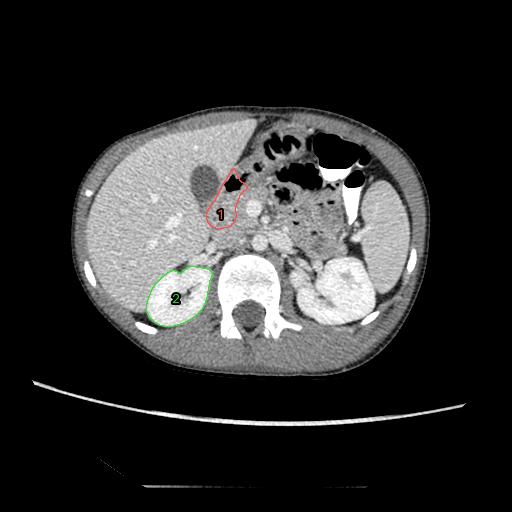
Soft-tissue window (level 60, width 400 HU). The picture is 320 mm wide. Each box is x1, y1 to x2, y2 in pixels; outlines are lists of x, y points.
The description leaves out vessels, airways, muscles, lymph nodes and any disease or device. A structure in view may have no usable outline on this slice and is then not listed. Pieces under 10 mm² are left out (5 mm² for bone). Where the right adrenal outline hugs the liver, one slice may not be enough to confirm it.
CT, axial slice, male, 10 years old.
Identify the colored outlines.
1: duodenum
2: right kidney
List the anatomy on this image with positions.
- Vertebral canal: x1=235 y1=301 x2=264 y2=326
- Liver: outline [243, 119, 254, 119, 256, 123, 225, 176, 222, 177, 206, 163, 196, 165, 191, 171, 191, 194, 208, 227, 205, 246, 153, 281, 142, 311, 134, 311, 114, 300, 96, 275, 86, 241, 90, 210, 106, 179, 126, 156, 153, 138]
- Gallbladder: x1=191 y1=165 x2=220 y2=208
- Spleen: outline [379, 179, 388, 182, 396, 191, 405, 209, 409, 225, 409, 244, 401, 272, 395, 283, 382, 292, 376, 288, 364, 254, 361, 209, 366, 191]
- Stomach: outline [275, 128, 290, 128, 301, 134, 304, 139, 303, 152, 265, 174, 255, 182, 245, 182, 241, 178, 236, 165, 252, 152, 255, 144, 261, 137]
- Pancreas: outline [257, 187, 266, 188, 268, 191, 267, 197, 263, 203, 259, 199, 248, 199, 246, 201, 246, 214, 257, 220, 257, 222, 252, 227, 243, 227, 240, 223, 238, 216, 238, 204, 246, 191]; x1=337 y1=243 x2=347 y2=255
- Duodenum: outline [233, 168, 235, 169, 239, 179, 247, 186, 247, 188, 242, 192, 237, 201, 235, 207, 235, 221, 228, 227, 218, 229, 211, 226, 207, 222, 206, 212, 215, 199, 228, 174]
- Small bowel: outline [300, 157, 311, 159, 325, 182, 339, 182, 343, 226, 334, 256, 319, 259, 297, 245, 272, 203, 268, 177]
- Large bowel: outline [319, 131, 333, 132, 360, 142, 371, 154, 371, 161, 365, 171, 367, 180, 359, 196, 357, 217, 350, 224, 346, 218, 342, 180, 326, 180, 307, 148, 309, 136]
- Right kidney: outline [189, 266, 207, 268, 212, 272, 207, 297, 202, 309, 194, 317, 183, 323, 173, 326, 157, 324, 146, 312, 146, 303, 152, 287, 167, 272, 175, 270, 180, 273]
- Left kidney: outline [340, 257, 352, 257, 362, 262, 374, 287, 374, 306, 362, 317, 338, 324, 324, 324, 301, 310, 289, 274, 292, 270, 300, 271, 319, 301, 324, 306, 331, 307, 332, 303, 317, 290, 314, 280, 328, 261]
- Bone: x1=84 y1=262 x2=95 y2=286; x1=135 y1=322 x2=156 y2=334; outline [240, 255, 255, 255, 272, 264, 279, 281, 279, 315, 287, 322, 301, 326, 299, 330, 285, 327, 276, 338, 270, 333, 266, 336, 264, 334, 266, 309, 258, 301, 248, 298, 238, 302, 231, 310, 234, 325, 241, 337, 228, 338, 221, 335, 222, 309, 218, 297, 218, 280, 224, 265]; x1=362 y1=311 x2=378 y2=324; x1=407 y1=249 x2=416 y2=272
- Body surface (skin): outline [234, 105, 301, 106, 347, 116, 394, 142, 410, 158, 423, 180, 430, 221, 427, 261, 419, 291, 393, 338, 374, 357, 349, 371, 323, 377, 218, 375, 164, 363, 144, 352, 119, 331, 92, 303, 78, 279, 70, 242, 72, 211, 80, 182, 94, 161, 112, 143, 128, 134, 199, 110]